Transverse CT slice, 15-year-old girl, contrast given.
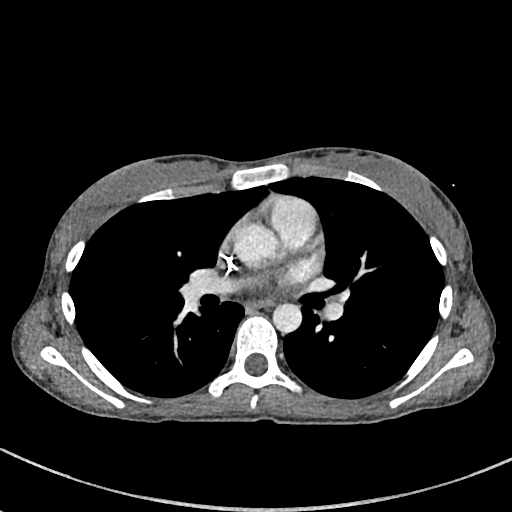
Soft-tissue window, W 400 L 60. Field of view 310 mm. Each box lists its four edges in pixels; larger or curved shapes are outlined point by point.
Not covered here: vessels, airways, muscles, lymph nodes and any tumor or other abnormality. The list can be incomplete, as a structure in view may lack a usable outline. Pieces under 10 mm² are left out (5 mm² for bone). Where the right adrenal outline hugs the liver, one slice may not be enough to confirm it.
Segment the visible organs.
Right breast: outline (145, 160) (208, 161) (218, 164) (219, 171) (214, 178) (203, 183) (155, 189) (119, 204) (70, 247) (56, 273) (52, 275) (49, 271) (52, 238) (69, 208) (103, 177) (124, 166)
Right lung: outline (259, 186) (265, 187) (266, 193) (225, 232) (215, 246) (214, 263) (191, 270) (177, 288) (183, 304) (171, 323) (171, 350) (183, 368) (176, 331) (188, 313) (199, 318) (202, 316) (200, 309) (203, 305) (200, 302) (203, 296) (212, 294) (217, 297) (219, 306) (223, 302) (234, 302) (243, 309) (221, 368) (200, 387) (172, 397) (149, 395) (125, 385) (92, 352) (76, 322) (70, 281) (90, 239) (111, 218) (135, 204) (239, 192)
Heart: outline (276, 195) (304, 200) (315, 211) (323, 236) (321, 271) (309, 286) (294, 293) (230, 295) (222, 292) (216, 284) (216, 263) (222, 243) (246, 214)
Vertebral canal: left=245, top=355, right=267, bottom=375
Esophagus: left=250, top=298, right=274, bottom=313
Left lung: outline (311, 177) (361, 184) (392, 198) (425, 233) (443, 273) (437, 321) (426, 343) (396, 381) (362, 397) (334, 397) (317, 391) (292, 370) (284, 354) (284, 339) (302, 324) (303, 310) (323, 302) (320, 308) (311, 308) (319, 318) (313, 328) (313, 332) (318, 333) (326, 322) (334, 322) (344, 314) (351, 286) (364, 274) (381, 267) (366, 266) (368, 251) (365, 249) (359, 257) (359, 268) (346, 287) (330, 292) (338, 283) (324, 273) (326, 239) (318, 211) (307, 199) (278, 189) (278, 184) (284, 180)
Left breast: outline (334, 151) (391, 158) (422, 174) (455, 215) (465, 238) (464, 258) (456, 261) (442, 239) (391, 185) (353, 169) (330, 165) (316, 159) (321, 154)
Bone: outline (47, 346) (54, 348) (67, 363) (88, 383) (105, 394) (117, 398) (123, 403) (123, 406) (117, 407) (96, 393) (67, 368) (46, 361) (41, 356) (40, 352); left=61, top=293, right=74, bottom=323; outline (79, 242) (83, 243) (83, 250) (76, 264) (69, 271) (66, 269) (65, 266) (68, 254) (71, 249); outline (83, 348) (88, 350) (94, 356) (124, 390) (129, 394) (138, 398) (142, 398) (148, 402) (138, 401) (119, 394) (104, 383) (88, 365) (82, 354); left=140, top=189, right=172, bottom=201; outline (253, 317) (265, 319) (273, 328) (277, 340) (274, 352) (277, 367) (299, 389) (292, 390) (278, 383) (270, 383) (256, 388) (241, 382) (233, 382) (225, 386) (218, 396) (214, 396) (209, 390) (210, 386) (217, 378) (228, 373) (233, 368) (237, 353) (238, 332) (244, 322) with a hole (253, 352) (262, 353) (268, 361) (268, 369) (258, 377) (249, 375) (243, 366) (246, 357); left=233, top=164, right=286, bottom=189; left=251, top=395, right=257, bottom=407; left=346, top=172, right=379, bottom=189; outline (462, 348) (466, 348) (471, 353) (473, 359) (470, 362) (443, 371) (420, 392) (401, 402) (395, 407) (392, 407) (390, 405) (390, 402) (392, 400) (410, 394) (428, 382); outline (436, 336) (438, 339) (436, 347) (428, 361) (409, 381) (399, 386) (408, 377) (408, 371) (422, 350); left=430, top=237, right=446, bottom=264; left=439, top=286, right=452, bottom=317
Body surface (skin): outline (324, 146) (361, 148) (402, 160) (433, 182) (461, 216) (471, 242) (475, 278) (493, 315) (497, 336) (497, 355) (493, 366) (481, 385) (468, 397) (444, 407) (350, 425) (294, 425) (274, 421) (146, 422) (93, 415) (75, 409) (43, 390) (20, 368) (12, 353) (12, 334) (40, 280) (52, 233) (70, 205) (97, 180) (127, 164) (158, 156) (203, 154) (230, 160) (254, 160)